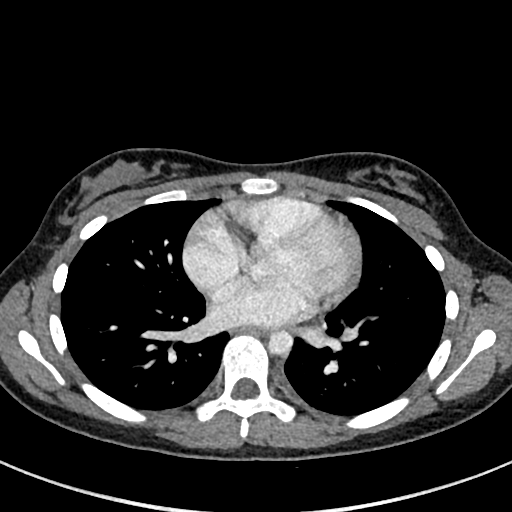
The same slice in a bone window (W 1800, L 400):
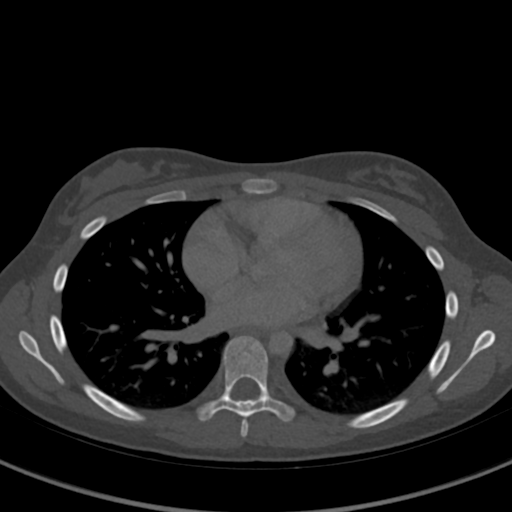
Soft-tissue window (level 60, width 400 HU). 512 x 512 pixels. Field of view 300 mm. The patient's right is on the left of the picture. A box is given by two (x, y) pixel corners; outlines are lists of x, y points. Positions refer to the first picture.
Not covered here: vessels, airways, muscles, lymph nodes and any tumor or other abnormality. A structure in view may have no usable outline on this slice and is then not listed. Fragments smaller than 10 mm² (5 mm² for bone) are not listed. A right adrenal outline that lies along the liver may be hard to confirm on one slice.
Axial CT image, 12-year-old female, contrast given.
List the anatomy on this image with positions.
Right breast: outline (119, 158) (161, 159) (188, 164) (191, 169) (190, 177) (109, 193) (85, 208) (67, 227) (61, 226) (57, 221) (58, 212) (78, 188) (80, 178)
Right lung: outline (199, 200) (215, 202) (197, 217) (187, 231) (181, 248) (181, 265) (202, 295) (205, 312) (195, 323) (182, 329) (147, 329) (140, 336) (172, 344) (193, 344) (223, 332) (228, 337) (217, 371) (195, 397) (174, 407) (136, 407) (95, 385) (70, 352) (61, 319) (62, 291) (68, 270) (86, 241) (110, 222) (150, 204) with a hole (149, 343) (157, 347) (147, 351) (145, 347) with a hole (170, 345) (178, 356) (173, 364) (167, 361) (166, 351)
Heart: outline (260, 194) (288, 195) (328, 206) (347, 218) (359, 239) (361, 271) (356, 286) (334, 307) (300, 327) (273, 329) (218, 323) (208, 315) (203, 294) (183, 266) (184, 242) (201, 215) (233, 198)
Esophagus: outline (237, 327) (262, 328) (269, 330) (271, 333) (270, 336) (264, 340) (251, 334) (233, 334) (231, 330)
Spinal canal: outline (243, 379) (251, 380) (255, 384) (258, 391) (255, 397) (239, 398) (233, 394) (232, 392) (234, 387) (239, 381)
Left lung: outline (335, 202) (365, 208) (399, 228) (423, 251) (437, 272) (445, 295) (441, 335) (424, 368) (389, 401) (349, 414) (325, 411) (311, 405) (296, 391) (284, 370) (296, 340) (319, 350) (328, 348) (334, 353) (340, 352) (344, 343) (360, 336) (360, 327) (367, 319) (374, 319) (367, 316) (352, 326) (345, 324) (337, 336) (327, 331) (327, 316) (360, 286) (363, 270) (360, 234) (348, 216) (332, 204) with a hole (330, 359) (336, 359) (340, 367) (335, 374) (326, 376) (322, 370)
Left breast: outline (374, 163) (393, 164) (414, 173) (429, 186) (440, 202) (440, 205) (435, 209) (431, 209) (417, 200) (392, 189) (353, 182) (346, 179) (346, 173) (350, 169)
Skeleton: outline (21, 330) (27, 332) (34, 338) (37, 342) (39, 352) (42, 357) (54, 367) (63, 379) (64, 382) (62, 384) (58, 382) (53, 374) (40, 361) (28, 353) (22, 347) (18, 339) (18, 334); outline (51, 315) (54, 315) (59, 319) (65, 337) (66, 346) (61, 353) (56, 348) (51, 337) (49, 328) (49, 320); outline (62, 264) (66, 265) (67, 273) (62, 289) (56, 292) (52, 285) (53, 276) (58, 267); outline (99, 216) (104, 216) (106, 218) (104, 224) (89, 237) (82, 239) (80, 237) (80, 232) (82, 229) (89, 222); outline (84, 384) (89, 384) (93, 386) (137, 412) (143, 416) (144, 419) (140, 421) (129, 421) (126, 419) (116, 417) (104, 410) (87, 395) (82, 387); outline (174, 190) (183, 190) (186, 196) (185, 199) (177, 198) (153, 203) (145, 202) (147, 199) (153, 196) (166, 192) (171, 192); outline (239, 336) (251, 336) (261, 344) (267, 356) (266, 386) (268, 393) (273, 399) (284, 403) (294, 411) (289, 421) (283, 421) (271, 411) (253, 413) (246, 418) (248, 429) (243, 437) (240, 434) (243, 418) (233, 411) (220, 409) (209, 419) (201, 421) (198, 418) (198, 409) (216, 400) (224, 392) (224, 351) (228, 343) with a hole (241, 377) (249, 377) (257, 383) (260, 389) (257, 398) (233, 400) (230, 397) (233, 385); outline (249, 179) (272, 180) (275, 183) (276, 187) (274, 190) (270, 192) (248, 193) (243, 189) (243, 183); outline (402, 398) (407, 399) (407, 403) (395, 415) (385, 421) (366, 428) (355, 428) (348, 425) (348, 423) (357, 416); outline (350, 198) (360, 198) (376, 204) (394, 216) (397, 221) (395, 222) (363, 205) (355, 203) (351, 201); outline (427, 246) (432, 246) (439, 252) (444, 262) (443, 269) (437, 269) (430, 261) (425, 251); outline (445, 340) (449, 340) (450, 342) (449, 354) (446, 362) (439, 373) (434, 378) (431, 379) (428, 372) (428, 366) (437, 349); outline (485, 329) (490, 329) (495, 334) (494, 342) (489, 347) (478, 352) (463, 367) (449, 385) (443, 391) (437, 393) (436, 391) (439, 386) (466, 360) (471, 351) (475, 339); outline (449, 291) (454, 292) (458, 299) (458, 312) (456, 316) (452, 319) (449, 318) (446, 314) (446, 296)
Outer skin contour: outline (130, 148) (173, 148) (246, 164) (284, 162) (335, 152) (377, 152) (416, 165) (447, 192) (468, 227) (480, 240) (510, 258) (510, 392) (467, 421) (430, 437) (379, 451) (306, 461) (214, 461) (138, 451) (79, 435) (36, 415) (0, 386) (1, 268) (29, 242) (52, 200) (69, 180) (100, 158)